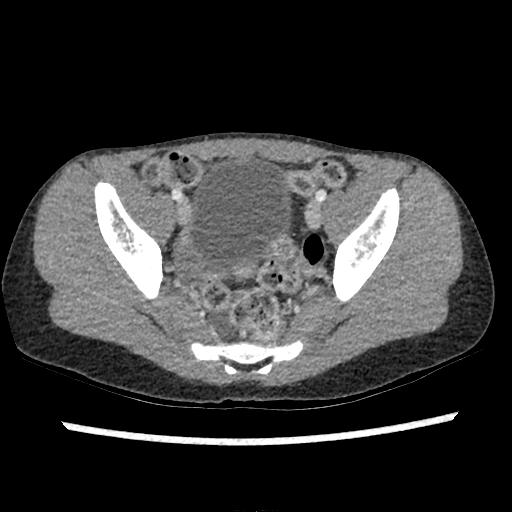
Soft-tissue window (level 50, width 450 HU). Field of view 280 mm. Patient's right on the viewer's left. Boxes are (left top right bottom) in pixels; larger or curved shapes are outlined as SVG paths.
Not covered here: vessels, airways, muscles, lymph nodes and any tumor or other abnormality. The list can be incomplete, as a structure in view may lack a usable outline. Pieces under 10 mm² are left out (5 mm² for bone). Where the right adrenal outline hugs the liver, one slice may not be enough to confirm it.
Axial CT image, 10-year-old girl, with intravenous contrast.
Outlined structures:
- Large bowel: (142 149 204 189); outline M312 231L319 233L325 242L323 260L295 292H275L281 307V321L274 329L251 336L232 324L227 311H209L206 308L200 282L209 267L250 265L265 257L284 236H291L299 245Z; (288 159 347 198); area 30.9 cm²
- Small bowel: (172 227 192 260); area 1.3 cm²
- Gonad: (180 255 205 272); area 1.0 cm²
- Bladder: outline M243 157L265 160L283 171L291 209L289 225L260 258L234 265H213L201 259L190 243L188 224L192 194L214 162Z; area 27.2 cm²
- Bone: outline M99 182L108 183L115 189L127 214L160 249L162 279L154 298L146 297L137 287L101 234L94 192Z; (191 341 302 363); (225 365 236 374); (258 364 271 374); outline M392 188L395 189L399 198L398 223L392 242L362 286L349 299L342 301L337 297L332 281L337 249L371 213L382 194Z
- Body surface (skin): outline M221 132L291 134L352 148L396 152L417 158L437 171L466 205L489 261L494 287L493 310L480 340L466 352L437 366L365 393L326 401H167L98 383L37 361L24 353L16 342L1 298V266L28 204L46 180L70 159L90 150L139 146Z